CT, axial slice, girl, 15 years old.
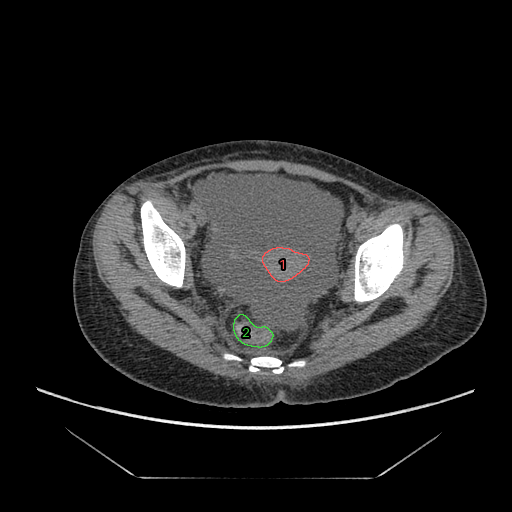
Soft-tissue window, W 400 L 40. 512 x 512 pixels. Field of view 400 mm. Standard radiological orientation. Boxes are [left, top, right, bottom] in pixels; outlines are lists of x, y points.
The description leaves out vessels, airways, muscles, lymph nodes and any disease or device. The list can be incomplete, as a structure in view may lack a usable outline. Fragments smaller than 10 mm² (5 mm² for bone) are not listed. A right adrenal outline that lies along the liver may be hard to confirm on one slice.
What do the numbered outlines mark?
1: uterus and cervix
2: rectum
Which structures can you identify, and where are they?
Rectum: [233, 314, 273, 347]. Uterus and cervix at [262, 247, 309, 281]. Skeleton at [141, 202, 185, 286]; [226, 355, 236, 359]; [250, 357, 282, 373]; [295, 362, 302, 365]; outline 393,224 397,224 402,232 403,262 401,269 387,289 380,295 373,299 359,301 354,296 355,262 358,249 363,243 379,235. Outer skin contour at outline 238,140 272,140 322,150 405,186 432,202 463,233 481,275 485,313 474,334 430,366 390,387 352,399 311,405 278,403 245,409 201,405 145,387 109,365 84,336 74,307 74,267 88,221 112,191 144,168 189,150.